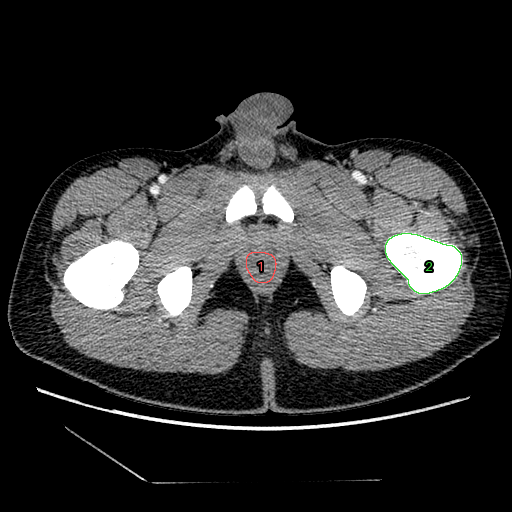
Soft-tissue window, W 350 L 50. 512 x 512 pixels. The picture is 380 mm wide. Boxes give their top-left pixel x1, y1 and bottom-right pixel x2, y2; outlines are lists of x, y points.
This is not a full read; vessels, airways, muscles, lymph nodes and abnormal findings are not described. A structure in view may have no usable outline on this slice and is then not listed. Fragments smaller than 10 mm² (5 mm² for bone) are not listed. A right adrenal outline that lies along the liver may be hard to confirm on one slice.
Pediatric CT, axial slice, 15 y, boy, with intravenous and oral contrast.
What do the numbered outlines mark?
1: rectum
2: left proximal femur
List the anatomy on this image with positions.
Rectum: outline [251, 252, 265, 252, 271, 254, 274, 257, 276, 263, 275, 270, 272, 278, 269, 281, 257, 282, 252, 278, 248, 272, 246, 268, 246, 257]; 4.3 cm². Prostate: outline [254, 222, 268, 223, 275, 228, 276, 240, 273, 244, 254, 245, 248, 241, 245, 234, 245, 230, 249, 224]; 3.6 cm². Right proximal femur at outline [115, 241, 130, 244, 136, 250, 139, 259, 137, 267, 120, 289, 123, 296, 116, 305, 103, 309, 86, 305, 68, 289, 64, 282, 66, 271, 73, 263, 96, 247]; 19.4 cm². Left proximal femur at outline [401, 233, 417, 234, 454, 246, 461, 254, 461, 265, 455, 278, 448, 285, 436, 291, 429, 293, 414, 291, 409, 286, 408, 280, 390, 262, 385, 253, 387, 240]; 18.2 cm². Other bones at outline [181, 267, 187, 267, 191, 271, 191, 297, 189, 303, 180, 313, 177, 315, 171, 315, 164, 307, 160, 299, 158, 294, 158, 285, 168, 274]; outline [244, 186, 248, 187, 253, 193, 256, 206, 255, 211, 233, 221, 228, 221, 226, 219, 226, 209, 234, 195]; outline [271, 187, 273, 187, 279, 193, 293, 212, 293, 218, 290, 221, 285, 221, 273, 213, 266, 213, 264, 211, 262, 199, 266, 191]; outline [336, 266, 342, 266, 347, 270, 353, 272, 358, 275, 365, 283, 366, 289, 363, 302, 351, 315, 345, 314, 339, 308, 332, 293, 330, 273]. Skin surface: outline [264, 92, 284, 97, 291, 105, 295, 125, 321, 142, 341, 144, 365, 138, 412, 140, 443, 151, 463, 167, 484, 197, 510, 261, 510, 292, 494, 341, 452, 371, 419, 389, 366, 407, 307, 416, 266, 413, 251, 417, 212, 417, 168, 411, 112, 395, 25, 354, 10, 326, 8, 302, 28, 227, 52, 182, 74, 163, 102, 152, 124, 148, 182, 150, 199, 144, 215, 132, 223, 116, 246, 98].